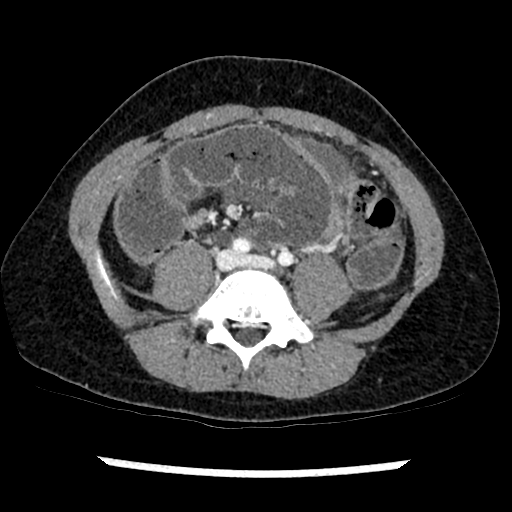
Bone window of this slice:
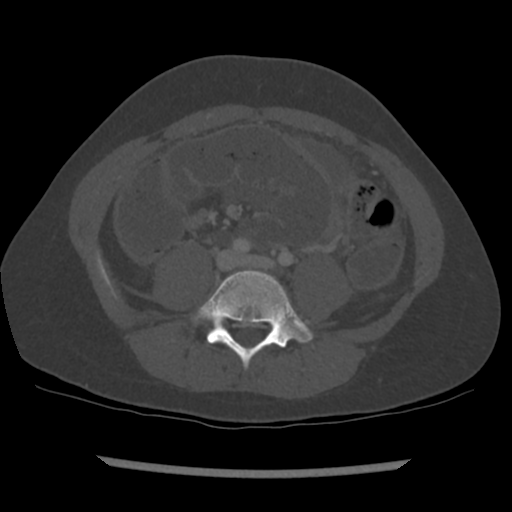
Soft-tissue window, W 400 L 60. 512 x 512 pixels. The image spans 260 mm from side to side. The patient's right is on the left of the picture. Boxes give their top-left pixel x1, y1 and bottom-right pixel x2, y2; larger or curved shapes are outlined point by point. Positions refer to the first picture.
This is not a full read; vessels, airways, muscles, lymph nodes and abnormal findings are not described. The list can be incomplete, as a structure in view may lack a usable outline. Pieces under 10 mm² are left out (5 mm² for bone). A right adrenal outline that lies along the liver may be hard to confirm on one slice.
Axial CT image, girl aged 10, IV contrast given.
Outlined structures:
| Label | Position |
|---|---|
| Large bowel | outline [153, 156, 163, 159, 172, 181, 181, 189, 187, 207, 187, 219, 185, 230, 177, 242, 154, 262, 142, 265, 122, 248, 116, 235, 113, 212, 116, 198, 127, 179, 141, 163]; outline [392, 232, 402, 243, 402, 255, 394, 277, 387, 284, 376, 289, 365, 291, 357, 289, 350, 281, 347, 273, 349, 258, 368, 240] |
| Small bowel | outline [240, 125, 265, 126, 283, 133, 302, 147, 334, 182, 360, 177, 372, 182, 396, 203, 402, 234, 389, 230, 361, 242, 347, 233, 339, 233, 327, 242, 314, 245, 288, 242, 268, 249, 259, 248, 250, 238, 239, 235, 236, 225, 254, 220, 261, 213, 245, 202, 224, 206, 217, 192, 207, 193, 199, 199, 187, 199, 172, 176, 166, 152, 178, 142] |
| Bone | outline [98, 255, 111, 287, 105, 282, 100, 273, 97, 262]; outline [248, 269, 264, 272, 280, 285, 293, 310, 311, 332, 312, 338, 306, 342, 291, 338, 284, 347, 274, 343, 264, 346, 251, 357, 245, 368, 239, 356, 227, 345, 221, 342, 208, 343, 206, 336, 214, 326, 211, 320, 201, 319, 197, 322, 194, 318, 199, 308, 227, 278] with a hole [226, 317, 243, 323, 267, 321, 271, 329, 261, 341, 246, 348, 222, 325] |
| Body surface (skin) | outline [224, 55, 299, 60, 345, 76, 388, 110, 446, 180, 483, 246, 499, 299, 499, 322, 493, 346, 482, 365, 465, 381, 439, 395, 382, 411, 269, 423, 237, 423, 113, 401, 59, 379, 34, 366, 23, 356, 1, 300, 1, 255, 64, 164, 129, 96, 176, 66] |